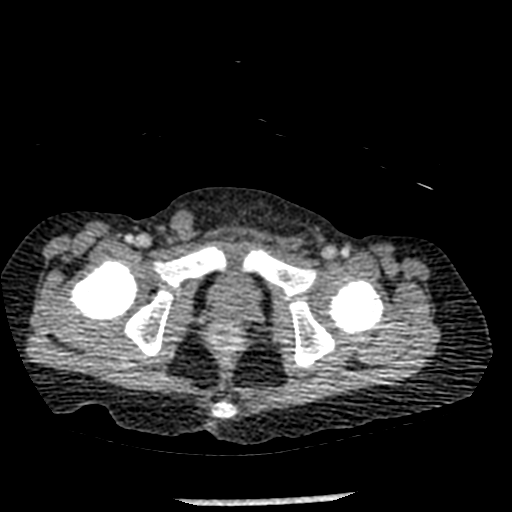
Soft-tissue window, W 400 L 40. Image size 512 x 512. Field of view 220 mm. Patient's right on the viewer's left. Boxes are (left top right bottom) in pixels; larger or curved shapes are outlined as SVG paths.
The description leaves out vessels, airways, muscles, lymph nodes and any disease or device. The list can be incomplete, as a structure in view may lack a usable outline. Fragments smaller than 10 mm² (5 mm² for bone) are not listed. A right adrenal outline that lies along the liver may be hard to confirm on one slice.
Axial CT image, boy aged 2, IV and oral contrast given.
On this slice:
| Label | Position |
|---|---|
| Urinary bladder | outline M225 270L247 274L258 284L262 292V300L256 313H226L206 303L205 296L208 288L213 280Z; 3.7 cm² |
| Rectum | outline M224 317H230L238 321L243 327L248 340L247 347L238 356L227 360L221 359L214 354L202 335L203 328L209 322Z; 2.7 cm² |
| Right proximal femur | outline M107 261L119 262L129 271L136 286V294L130 306L122 314L110 319H96L83 314L72 302L70 294L81 278Z; 5.3 cm² |
| Left proximal femur | outline M349 278H359L370 284L383 305L381 319L373 327L362 332H349L340 327L334 320L331 311V298L335 288L339 283Z; 4.2 cm² |
| Other bones | outline M161 290L168 292L172 298L170 300L165 325L163 327L164 330L162 333L160 348L154 355H146L127 335L125 328L127 322L141 308L150 304Z; outline M208 247H214L223 254L225 258V265L223 268L212 269L197 277H186L181 280L176 287L163 279L155 269L157 266L156 263L165 264Z; (214 402 235 416); outline M253 250H261L276 260L295 268L313 271L315 273V277L304 291L289 296L281 286L271 282L258 271L253 269L247 270L244 268V260Z; outline M297 301H303L306 303L312 317L334 341V346L331 351L315 359L307 367L299 366L294 359V355L296 353V338L290 305Z |
| Skin surface | outline M209 187L265 191L307 208L351 234L410 236L436 246L465 282L487 325L489 355L472 389L451 404L422 413L255 445L233 444L202 434H147L122 426L97 408L64 411L52 406L36 386L23 361L1 303L2 265L34 227L57 214L97 211L144 216L188 192Z |